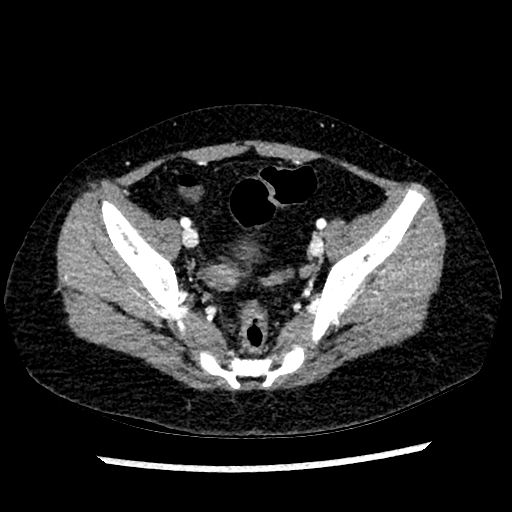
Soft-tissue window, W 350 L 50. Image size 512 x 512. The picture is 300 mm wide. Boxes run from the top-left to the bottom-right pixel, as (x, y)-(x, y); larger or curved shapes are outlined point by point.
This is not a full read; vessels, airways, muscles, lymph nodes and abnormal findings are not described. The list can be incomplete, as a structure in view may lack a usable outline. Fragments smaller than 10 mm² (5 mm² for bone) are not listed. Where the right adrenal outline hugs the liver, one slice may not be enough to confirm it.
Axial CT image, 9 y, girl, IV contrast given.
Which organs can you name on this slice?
Large intestine, gonads (ovaries), urinary bladder, rectum and uterus and cervix.
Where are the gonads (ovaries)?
Outline (219, 263) (233, 264) (241, 274) (242, 278) (239, 284) (229, 291) (221, 291) (214, 289) (206, 284) (200, 276) (200, 271) (203, 268); (299, 264)-(312, 277).
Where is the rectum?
Outline (248, 306) (260, 307) (265, 311) (267, 316) (267, 339) (263, 349) (257, 353) (246, 351) (241, 339) (241, 314) (242, 311).
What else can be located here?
- Large intestine: outline (184, 172) (189, 172) (197, 177) (203, 187) (202, 197) (194, 203) (189, 203) (186, 201) (178, 191) (178, 180); outline (302, 164) (311, 165) (318, 178) (318, 187) (308, 200) (295, 205) (282, 206) (270, 221) (248, 229) (243, 228) (231, 216) (228, 210) (228, 197) (233, 185) (240, 178) (251, 176) (266, 165) (289, 168); (244, 300)-(257, 305)
- Urinary bladder: outline (242, 235) (247, 235) (256, 239) (261, 246) (261, 255) (256, 261) (252, 263) (239, 262) (234, 258) (232, 254) (233, 242)
- Uterus and cervix: outline (290, 267) (294, 271) (294, 276) (287, 278) (279, 283) (265, 285) (259, 280) (259, 277) (264, 277) (276, 271) (284, 270)
- Skeleton: outline (105, 201) (112, 204) (138, 235) (173, 268) (180, 295) (175, 314) (151, 295) (113, 246) (103, 220) (102, 206); outline (297, 347) (300, 347) (303, 350) (303, 360) (301, 364) (295, 370) (277, 376) (268, 386) (263, 385) (267, 377) (265, 373) (255, 376) (237, 374) (235, 379) (239, 384) (239, 387) (234, 388) (224, 377) (214, 375) (206, 370) (200, 361) (200, 355) (202, 353) (206, 353) (215, 360) (221, 369) (231, 372) (233, 370) (231, 364) (234, 359) (252, 361) (268, 359) (271, 361) (267, 370) (272, 372) (280, 368) (285, 356); outline (409, 190) (421, 194) (424, 199) (399, 243) (363, 278) (324, 332) (314, 340) (312, 331) (315, 312) (331, 269) (340, 260) (363, 246) (380, 230)
- Outer skin contour: outline (246, 103) (296, 106) (337, 118) (418, 161) (438, 176) (456, 196) (483, 238) (500, 286) (491, 337) (481, 364) (470, 379) (410, 409) (350, 429) (298, 437) (220, 438) (190, 435) (86, 409) (55, 395) (32, 376) (12, 331) (4, 304) (4, 288) (30, 225) (56, 187) (87, 157) (158, 122) (199, 108)